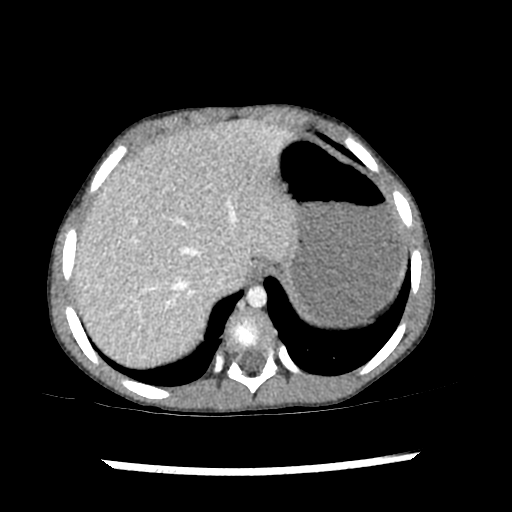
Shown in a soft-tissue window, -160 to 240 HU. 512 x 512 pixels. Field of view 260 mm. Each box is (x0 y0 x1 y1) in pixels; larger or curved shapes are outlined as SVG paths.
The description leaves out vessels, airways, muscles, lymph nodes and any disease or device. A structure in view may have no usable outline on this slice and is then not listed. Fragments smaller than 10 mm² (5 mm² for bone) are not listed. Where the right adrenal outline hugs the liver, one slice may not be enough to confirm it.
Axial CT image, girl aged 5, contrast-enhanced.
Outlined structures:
Liver: outline M237 119L263 122L295 134L279 146L271 170L273 185L291 209L293 231L289 249L279 261L252 256L245 268L244 282L233 291H226L224 284L215 280L210 287L209 307L199 336L187 351L151 366L135 367L122 363L94 341L82 319L76 298V260L90 207L108 178L150 144L177 132Z
Right lung: outline M238 292H241V296L225 322L219 345L207 369L197 379L181 385H153L130 377L110 363L111 361L133 370H147L183 359L191 354L204 340L214 306L220 300Z
Spinal canal: (241 351 264 369)
Esophagus: (249 258 272 278)
Left lung: outline M268 277L279 283L292 309L304 323L327 331L365 328L391 307L406 278L409 291L395 329L367 361L345 373L322 375L297 365L280 339L268 313V294L264 287Z
Stomach: outline M301 136L327 146L381 187L396 214L403 239L404 269L391 297L372 313L337 327L319 325L302 317L292 304L285 282V265L296 235V215L289 198L276 182L275 171L282 147Z
Skeleton: (62 231 75 277); outline M68 308L73 310L77 316L87 340L95 354L96 361L91 360L84 353L76 341L66 317V310Z; outline M119 147L124 148L125 151L123 155L101 184L96 189H93L92 182L96 173L108 157Z; outline M125 381H132L152 386L163 390L166 392L167 395L159 399L144 397L127 388L124 384Z; outline M269 357H271L274 362L275 371L271 376L263 381L253 391L243 383L233 379L228 373L232 364H236L246 377H256L262 372Z; (235 323 255 344); (280 348 295 370); (346 139 376 169); outline M400 326L404 327L403 334L393 350L375 367L367 372H364L363 370L365 366L386 344Z; (394 192 411 225); (411 251 421 290)
Outer skin contour: outline M257 104L301 106L341 121L359 134L403 181L423 219L433 261L434 303L427 329L416 346L393 367L356 395L331 405L197 416L127 400L80 369L56 339L48 311L47 280L58 228L100 156L124 129L136 121L174 109Z